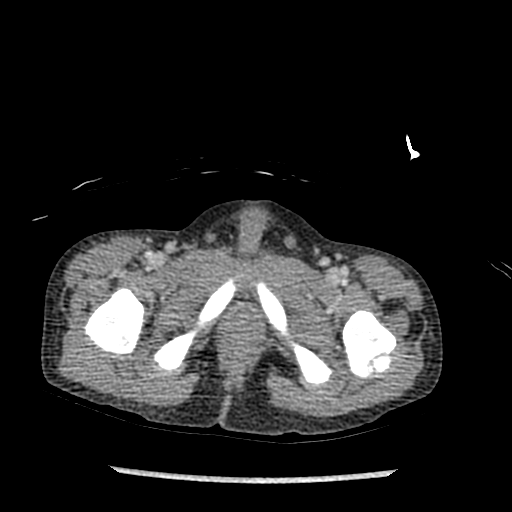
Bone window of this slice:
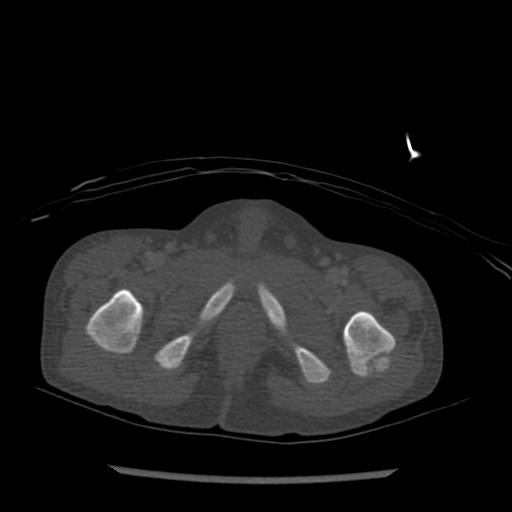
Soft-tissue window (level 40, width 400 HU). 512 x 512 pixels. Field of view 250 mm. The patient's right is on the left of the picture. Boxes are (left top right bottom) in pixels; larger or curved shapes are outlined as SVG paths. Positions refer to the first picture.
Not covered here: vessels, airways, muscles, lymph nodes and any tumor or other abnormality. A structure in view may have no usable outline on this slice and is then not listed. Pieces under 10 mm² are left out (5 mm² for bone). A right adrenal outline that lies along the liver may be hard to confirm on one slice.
CT, axial slice, boy aged 6, IV and oral contrast given.
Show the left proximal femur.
Outline M363 310L369 312L396 340L393 357L388 367L381 373L369 376H359L352 371L343 340V329L346 323L353 314Z; about 6.2 cm² on this slice.
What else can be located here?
Right proximal femur: outline M121 289L129 290L143 306L141 329L133 348L128 352L113 351L99 346L90 337L86 328L96 311Z; about 6.2 cm² on this slice
Other bones: outline M186 334L191 335V343L188 346L181 363L177 367L172 368L171 370L161 367L155 359V354L164 345L173 339Z; outline M229 281H231L234 287L233 295L224 308L217 315L208 320H203L200 316L206 302L213 293Z; outline M261 283L276 298L284 311L285 325L283 329H279L270 322L262 307L260 296L258 293V285Z; outline M297 346L303 347L313 353L331 371L326 381L316 384L306 380L296 356L295 348Z
Outer skin contour: outline M232 200L274 202L288 208L330 238L382 250L414 268L433 297L441 326V369L431 390L420 399L353 429L324 435H252L156 423L92 403L55 387L44 373L40 351L46 288L62 255L83 238L99 232L178 228L209 208Z